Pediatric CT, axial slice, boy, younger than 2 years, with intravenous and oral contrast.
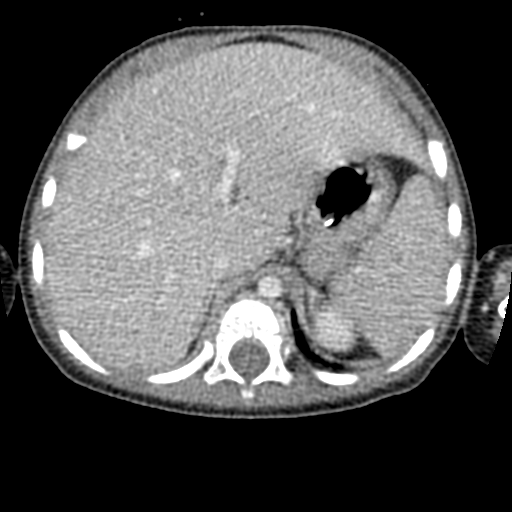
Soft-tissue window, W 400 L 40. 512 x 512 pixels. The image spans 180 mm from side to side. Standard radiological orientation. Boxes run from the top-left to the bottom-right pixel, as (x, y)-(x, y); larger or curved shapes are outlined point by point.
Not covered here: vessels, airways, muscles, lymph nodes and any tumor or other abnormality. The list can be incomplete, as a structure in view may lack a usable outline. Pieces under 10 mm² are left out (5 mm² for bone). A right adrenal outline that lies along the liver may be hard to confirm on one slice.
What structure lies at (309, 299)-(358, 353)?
Left kidney.
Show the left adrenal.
At (306, 285)-(326, 317).
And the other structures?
Vertebral canal: (228, 339)-(270, 378)
Left lung: (296, 330)-(318, 359)
Liver: outline (244, 42) (267, 42) (311, 50) (369, 78) (392, 98) (415, 128) (423, 144) (426, 164) (420, 165) (385, 153) (345, 155) (331, 163) (320, 173) (304, 204) (289, 221) (283, 243) (259, 263) (232, 273) (215, 285) (199, 328) (177, 363) (152, 373) (118, 373) (98, 363) (69, 335) (50, 300) (44, 260) (45, 235) (61, 182) (99, 115) (121, 91) (155, 72) (204, 52)
Spleen: outline (414, 175) (426, 176) (440, 190) (454, 254) (446, 275) (440, 310) (403, 353) (389, 358) (372, 348) (354, 320) (328, 293) (326, 283) (348, 264) (382, 223) (402, 186)
Stomach: outline (362, 155) (376, 157) (394, 176) (397, 192) (393, 203) (376, 228) (329, 277) (321, 284) (315, 283) (302, 269) (308, 239) (305, 214) (310, 195) (322, 173) (336, 161)
Bone: (32, 242)-(43, 283); (42, 178)-(55, 206); outline (60, 330) (64, 330) (91, 360) (100, 366) (105, 372) (98, 371) (77, 358) (64, 345) (60, 338); (67, 134)-(85, 149); outline (206, 341) (208, 341) (212, 345) (212, 355) (206, 359) (195, 371) (185, 378) (166, 383) (156, 383) (148, 379) (153, 375) (172, 371) (188, 364) (201, 353) (204, 348) (204, 343); outline (243, 299) (259, 301) (268, 306) (275, 316) (279, 326) (276, 334) (281, 338) (279, 355) (284, 368) (290, 375) (286, 383) (273, 379) (257, 384) (252, 382) (270, 363) (267, 348) (253, 334) (238, 339) (231, 346) (227, 356) (232, 369) (243, 380) (242, 383) (229, 378) (219, 379) (212, 383) (205, 380) (204, 376) (216, 358) (216, 337) (220, 331) (221, 320) (233, 304); (316, 372)-(356, 384); outline (429, 329) (433, 330) (433, 335) (425, 348) (405, 365) (396, 370) (389, 370) (410, 350) (419, 337); (428, 141)-(446, 177); (446, 263)-(460, 303); (448, 204)-(461, 236)
Body surface (skin): outline (261, 24) (322, 26) (365, 38) (397, 58) (427, 91) (449, 132) (461, 164) (478, 231) (476, 256) (479, 259) (498, 244) (510, 244) (511, 278) (507, 304) (510, 313) (494, 340) (486, 363) (467, 347) (460, 330) (445, 356) (417, 385) (361, 407) (293, 418) (195, 416) (131, 403) (75, 382) (53, 363) (37, 341) (26, 320) (21, 291) (18, 289) (14, 293) (12, 304) (1, 298) (1, 244) (5, 244) (16, 266) (19, 246) (10, 240) (18, 229) (32, 180) (56, 129) (89, 82) (117, 56) (159, 34) (194, 25)